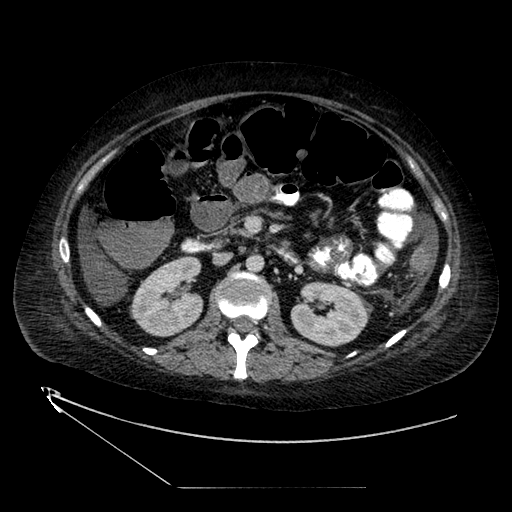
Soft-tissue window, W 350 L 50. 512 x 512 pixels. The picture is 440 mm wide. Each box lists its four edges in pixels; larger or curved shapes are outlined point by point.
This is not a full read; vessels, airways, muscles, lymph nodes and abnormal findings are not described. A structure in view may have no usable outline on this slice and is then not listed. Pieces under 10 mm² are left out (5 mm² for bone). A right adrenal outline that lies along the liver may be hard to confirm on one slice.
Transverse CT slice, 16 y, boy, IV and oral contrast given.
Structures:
Large bowel: outline (145, 136) (156, 139) (163, 148) (165, 176) (177, 202) (177, 211) (173, 219) (173, 235) (165, 248) (149, 264) (128, 270) (108, 255) (96, 234) (107, 216) (102, 181) (113, 159) (132, 142); outline (293, 98) (306, 98) (319, 109) (333, 110) (374, 133) (387, 146) (389, 154) (386, 161) (366, 179) (328, 187) (309, 183) (298, 170) (288, 176) (263, 172) (242, 139) (238, 122) (257, 106) (278, 105); left=408, top=242, right=430, bottom=271; area 130.9 cm²
Right kidney: outline (188, 255) (195, 256) (200, 261) (200, 270) (193, 280) (177, 286) (172, 295) (179, 297) (189, 293) (199, 294) (203, 301) (201, 312) (194, 322) (175, 333) (166, 336) (149, 333) (138, 325) (132, 315) (133, 298) (142, 282) (154, 270); area 29.6 cm²
Small bowel: outline (200, 116) (213, 116) (219, 120) (222, 123) (221, 134) (236, 133) (244, 149) (247, 171) (258, 172) (275, 183) (290, 181) (297, 184) (299, 195) (296, 202) (291, 206) (273, 201) (241, 202) (229, 188) (218, 183) (212, 166) (190, 170) (173, 178) (168, 170) (169, 153) (184, 141) (189, 124); left=191, top=192, right=233, bottom=230; outline (391, 158) (401, 166) (403, 185) (414, 198) (414, 226) (394, 262) (366, 286) (310, 269) (305, 263) (308, 249) (338, 232) (346, 233) (351, 239) (352, 255) (357, 252) (368, 255) (371, 252) (377, 238) (376, 219) (380, 210) (376, 206) (377, 196) (368, 186); area 92.7 cm²
Duodenum: left=180, top=237, right=225, bottom=252; outline (273, 244) (285, 246) (293, 250) (299, 256) (299, 260) (297, 263) (294, 265) (290, 265) (275, 255) (268, 247) (269, 245); area 7.0 cm²
Vertebral canal: left=235, top=314, right=251, bottom=332
Left kidney: outline (314, 282) (346, 288) (360, 298) (367, 314) (367, 322) (360, 333) (347, 343) (337, 346) (323, 345) (303, 336) (294, 327) (291, 309) (303, 301) (300, 294) (302, 288); area 27.8 cm²
Bone: left=60, top=238, right=69, bottom=261; left=86, top=308, right=101, bottom=325; left=143, top=348, right=156, bottom=355; outline (264, 300) (265, 301) (263, 304) (266, 307) (266, 312) (260, 318) (258, 318) (259, 316) (257, 313) (239, 313) (234, 316) (229, 316) (222, 310) (222, 306) (224, 304) (238, 310) (241, 308) (255, 310) (262, 304) (261, 302); outline (232, 332) (236, 333) (241, 340) (243, 340) (249, 334) (256, 334) (256, 336) (258, 337) (257, 343) (248, 350) (248, 354) (246, 356) (246, 377) (244, 378) (234, 377) (233, 372) (236, 368) (236, 351) (228, 341) (228, 336); outline (236, 272) (245, 272) (251, 276) (257, 277) (261, 281) (255, 281) (253, 279) (248, 280) (243, 277) (235, 278) (232, 274); outline (402, 330) (405, 330) (405, 333) (391, 345) (386, 346) (386, 343) (389, 339); left=439, top=265, right=450, bottom=287
Body surface (skin): outline (238, 60) (312, 64) (363, 78) (412, 110) (438, 141) (477, 206) (499, 283) (499, 306) (491, 336) (479, 356) (460, 374) (415, 393) (379, 403) (282, 412) (169, 399) (149, 391) (130, 389) (48, 361) (28, 345) (14, 312) (14, 273) (36, 204) (61, 160) (108, 109) (141, 86) (185, 68)